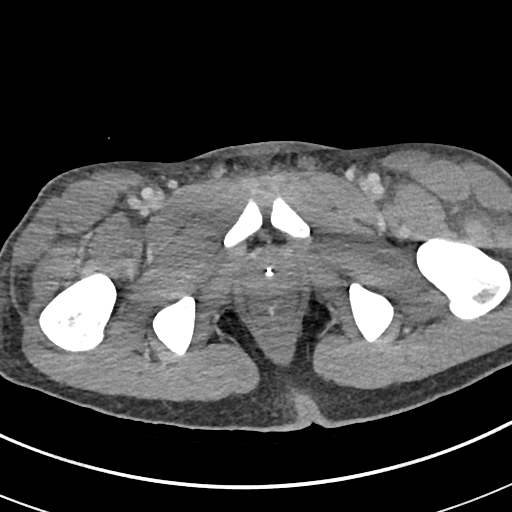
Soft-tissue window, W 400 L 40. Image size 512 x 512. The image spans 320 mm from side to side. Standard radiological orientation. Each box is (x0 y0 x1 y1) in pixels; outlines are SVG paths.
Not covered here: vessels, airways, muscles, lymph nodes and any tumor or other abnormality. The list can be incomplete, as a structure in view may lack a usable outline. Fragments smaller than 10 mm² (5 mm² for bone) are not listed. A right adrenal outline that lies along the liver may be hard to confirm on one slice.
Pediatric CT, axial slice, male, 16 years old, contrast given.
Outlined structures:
Right proximal femur: outline M93 275L107 277L115 290L113 305L102 329L103 336L97 345L90 349L71 350L61 347L45 334L40 324V316L58 295Z
Prostate: (244 252 295 291)
Rectum: (249 294 296 331)
Left proximal femur: outline M430 240L472 246L499 263L509 281L504 296L480 315L467 318L457 315L450 308L449 297L418 266V250Z
Other bones: (153 296 195 355); outline M251 200L255 203L258 208L261 216V224L255 231L240 241L231 246H226L224 244V239L227 233L237 222Z; outline M277 198H281L307 225L309 228L308 235L305 237L293 236L286 231L273 225L271 221V214L273 203Z; (349 283 393 341)
Skin surface: outline M273 140L311 142L340 148L405 142L448 144L477 152L510 172V368L406 413L346 427L313 426L286 432L187 429L131 421L74 405L1 377V242L51 180L74 168L102 162H173L227 146Z